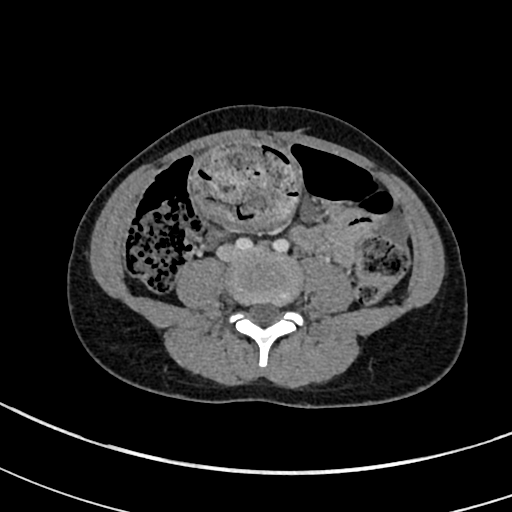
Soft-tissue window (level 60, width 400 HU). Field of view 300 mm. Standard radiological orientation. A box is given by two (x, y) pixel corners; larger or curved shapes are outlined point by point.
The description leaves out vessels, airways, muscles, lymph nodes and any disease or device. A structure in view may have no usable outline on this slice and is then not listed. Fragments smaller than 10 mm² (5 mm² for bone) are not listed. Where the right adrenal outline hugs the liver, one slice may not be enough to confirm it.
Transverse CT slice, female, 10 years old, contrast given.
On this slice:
- Large bowel: outline (241, 138) (297, 142) (348, 158) (368, 169) (389, 190) (394, 205) (384, 214) (375, 214) (304, 193) (289, 220) (271, 233) (249, 235) (209, 225) (173, 287) (164, 294) (152, 292) (126, 272) (122, 259) (122, 239) (137, 196) (148, 180) (177, 156); outline (366, 234) (378, 234) (394, 240) (406, 250) (409, 256) (409, 267) (400, 280) (378, 302) (371, 305) (361, 304) (355, 294) (356, 248) (361, 237); area 82.1 cm²
- Small bowel: outline (331, 204) (381, 216) (381, 225) (377, 231) (363, 233) (357, 239) (353, 259) (348, 267) (335, 264) (318, 253) (296, 245) (288, 238) (288, 229) (293, 224) (310, 226) (326, 223) (329, 220) (329, 206); area 10.9 cm²
- Bone: outline (288, 312) (298, 314) (302, 319) (302, 323) (300, 325) (294, 321) (294, 330) (278, 336) (271, 343) (267, 353) (267, 362) (264, 366) (261, 366) (259, 364) (260, 347) (257, 342) (251, 336) (242, 333) (236, 328) (236, 323) (239, 320) (238, 319) (230, 321) (230, 318) (236, 314) (241, 314) (242, 317) (239, 318) (241, 320) (247, 319) (262, 330) (265, 330) (282, 320) (285, 314)
- Body surface (skin): outline (238, 104) (297, 106) (344, 120) (390, 153) (440, 207) (459, 246) (467, 288) (467, 326) (456, 361) (433, 385) (409, 397) (356, 407) (308, 409) (261, 401) (204, 403) (134, 387) (107, 372) (87, 353) (72, 325) (66, 293) (72, 243) (87, 207) (121, 167) (159, 137) (194, 116)